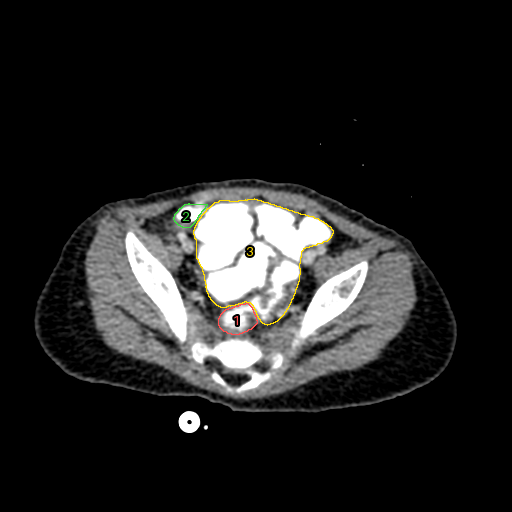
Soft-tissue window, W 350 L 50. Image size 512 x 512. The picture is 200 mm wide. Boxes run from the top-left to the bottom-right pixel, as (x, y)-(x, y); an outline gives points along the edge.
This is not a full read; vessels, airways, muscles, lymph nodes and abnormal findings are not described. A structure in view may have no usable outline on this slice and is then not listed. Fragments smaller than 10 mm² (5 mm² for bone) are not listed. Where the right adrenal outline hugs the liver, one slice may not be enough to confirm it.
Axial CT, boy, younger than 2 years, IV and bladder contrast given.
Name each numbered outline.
1: rectum
2: small intestine
3: large intestine
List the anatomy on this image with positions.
Small intestine: (173, 203)-(207, 227). Large intestine: outline (254, 198) (318, 218) (333, 230) (327, 241) (303, 249) (293, 298) (284, 314) (267, 325) (260, 321) (249, 302) (220, 307) (210, 299) (196, 258) (193, 234) (197, 221) (214, 202). Rectum at outline (245, 303) (248, 303) (252, 307) (256, 316) (257, 323) (251, 329) (239, 334) (231, 334) (223, 331) (218, 325) (218, 318) (220, 314) (225, 309). The skeleton is at outline (129, 232) (168, 271) (175, 282) (187, 317) (186, 335) (183, 341) (172, 330) (161, 310) (143, 289) (132, 271) (125, 243); outline (230, 340) (239, 340) (242, 342) (246, 341) (250, 343) (259, 350) (261, 353) (260, 357) (247, 367) (238, 368) (229, 367) (215, 355) (205, 355) (200, 362) (197, 361) (193, 356) (192, 347) (196, 343) (199, 343) (203, 347) (205, 346) (208, 349) (212, 350) (220, 343); (212, 373)-(225, 386); (237, 372)-(269, 391); outline (363, 261) (367, 264) (366, 275) (357, 295) (351, 303) (335, 317) (317, 327) (312, 333) (305, 337) (300, 337) (299, 332) (305, 313) (319, 288) (330, 278). Outer skin contour: outline (230, 179) (275, 181) (310, 188) (407, 239) (438, 280) (455, 317) (455, 346) (444, 369) (419, 388) (392, 399) (311, 412) (236, 410) (208, 402) (90, 382) (63, 371) (46, 354) (36, 336) (34, 311) (50, 271) (79, 224) (98, 209) (116, 201) (193, 183).